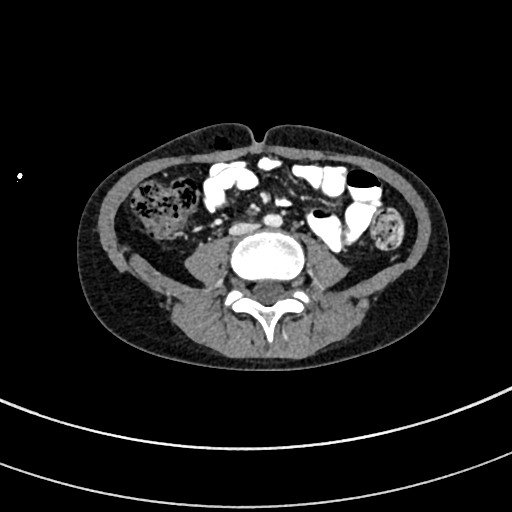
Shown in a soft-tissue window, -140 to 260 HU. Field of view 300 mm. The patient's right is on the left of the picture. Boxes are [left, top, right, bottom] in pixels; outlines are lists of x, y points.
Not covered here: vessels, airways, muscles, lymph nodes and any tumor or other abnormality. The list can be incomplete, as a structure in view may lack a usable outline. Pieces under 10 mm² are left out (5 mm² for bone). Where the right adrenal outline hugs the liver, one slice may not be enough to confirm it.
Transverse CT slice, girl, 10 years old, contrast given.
Structures:
Small intestine: outline 238,160 243,160 248,163 247,168 257,176 257,186 246,191 239,191 232,186 225,192 229,205 224,208 219,208 214,213 208,212 202,199 202,183 209,174 208,170 210,166 216,162 231,163; [258, 156, 283, 170]; [274, 197, 292, 206]; outline 294,164 363,168 373,172 380,179 383,205 375,211 367,228 353,244 345,245 339,252 332,251 311,230 304,215 310,208 322,207 332,210 343,222 345,208 351,202 348,191 346,189 338,197 331,197 314,190 303,177 292,174 291,167
Large intestine: outline 183,176 193,179 197,184 199,190 197,211 187,216 184,227 176,231 173,236 153,239 146,233 143,222 131,209 130,197 135,188 144,181 152,179 167,187 172,180; outline 387,207 394,208 400,214 403,220 404,234 401,243 396,248 390,250 382,250 375,245 374,240 370,237 369,229 376,212 381,208
Skeleton: outline 234,290 240,292 243,298 249,298 265,307 271,307 280,300 294,299 302,304 303,309 300,312 284,312 275,323 272,340 269,341 263,326 254,316 247,312 237,312 232,308 231,304 227,305 225,303 228,295; outline 269,233 280,233 289,236 299,245 303,255 303,264 299,272 289,279 270,277 248,279 240,276 231,263 232,254 237,245 248,236 261,236; [294, 291, 308, 302]
Outer skin contour: outline 216,124 239,124 259,140 269,130 286,124 317,128 354,140 410,170 437,199 449,236 447,276 433,310 410,333 380,349 337,363 292,371 238,371 193,365 153,355 117,337 94,314 80,283 76,240 86,203 92,193 121,166 183,134